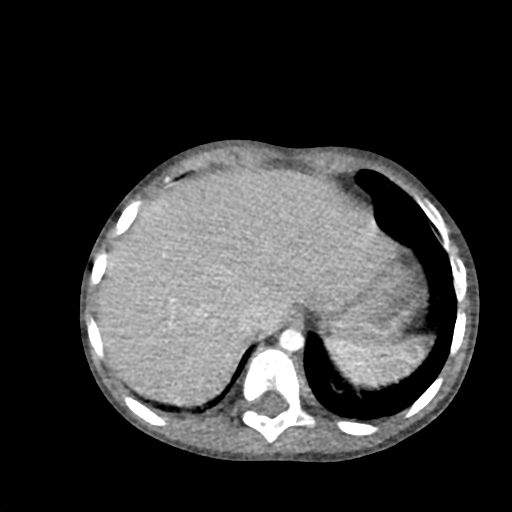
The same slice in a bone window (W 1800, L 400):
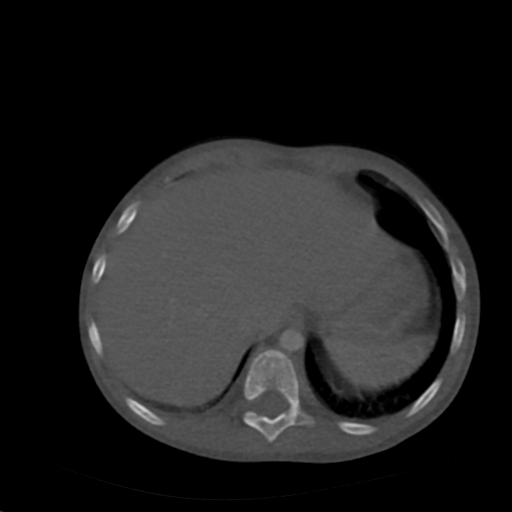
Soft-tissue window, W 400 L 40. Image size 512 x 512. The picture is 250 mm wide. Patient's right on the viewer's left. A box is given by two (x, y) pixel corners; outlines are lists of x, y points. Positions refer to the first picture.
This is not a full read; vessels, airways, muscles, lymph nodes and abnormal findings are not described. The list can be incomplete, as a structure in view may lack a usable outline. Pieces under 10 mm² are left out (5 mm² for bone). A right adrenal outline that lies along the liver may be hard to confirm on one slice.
Transverse CT slice, girl aged 5, with contrast.
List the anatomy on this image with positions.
| Label | Position |
|---|---|
| Spinal canal | (259, 392)-(282, 415) |
| Left lung | outline (363, 171) (381, 176) (386, 187) (406, 195) (424, 214) (451, 271) (455, 320) (445, 360) (435, 378) (417, 398) (393, 413) (349, 417) (333, 411) (310, 384) (304, 364) (308, 341) (311, 338) (318, 340) (319, 354) (315, 358) (331, 391) (340, 398) (363, 400) (364, 395) (374, 397) (383, 390) (399, 386) (427, 360) (438, 339) (442, 308) (440, 290) (430, 280) (418, 251) (393, 237) (379, 224) (376, 201) (357, 180) |
| Heart | (346, 194)-(373, 220) |
| Esophagus | (285, 305)-(304, 325) |
| Liver | outline (266, 168) (296, 172) (332, 187) (341, 196) (351, 216) (389, 238) (399, 249) (398, 254) (384, 264) (341, 309) (321, 314) (301, 302) (292, 303) (276, 326) (247, 337) (227, 382) (207, 401) (181, 405) (138, 393) (114, 371) (104, 347) (99, 321) (104, 279) (119, 242) (138, 213) (173, 186) (212, 173) |
| Spleen | outline (424, 335) (432, 336) (433, 341) (420, 363) (403, 377) (377, 385) (363, 385) (347, 377) (335, 364) (326, 346) (328, 338) (363, 346) (379, 346) |
| Stomach | outline (391, 262) (408, 268) (421, 288) (419, 307) (404, 330) (395, 339) (380, 344) (363, 344) (334, 335) (329, 327) (330, 318) (352, 302) (377, 273) |
| Skeleton | (88, 321)-(102, 356); (92, 254)-(106, 283); (116, 202)-(139, 233); outline (128, 397) (146, 407) (162, 419) (164, 423) (162, 425) (156, 425) (140, 417) (126, 403) (125, 399); outline (269, 349) (279, 350) (291, 361) (299, 386) (299, 408) (313, 421) (311, 424) (288, 426) (272, 441) (269, 441) (243, 419) (248, 411) (273, 419) (286, 412) (290, 407) (286, 398) (277, 389) (266, 389) (252, 400) (247, 399) (244, 394) (244, 384) (253, 359); (338, 422)-(375, 435); outline (438, 379) (441, 379) (441, 382) (433, 397) (422, 408) (408, 416) (407, 414) (415, 402); outline (422, 199) (426, 199) (441, 217) (441, 220) (447, 233) (448, 248) (445, 247) (445, 241) (441, 232) (419, 203) (419, 201); (451, 257)-(466, 300); (452, 314)-(465, 352) |
| Outer skin contour | outline (229, 138) (286, 146) (349, 146) (375, 152) (397, 162) (417, 177) (459, 227) (469, 247) (478, 283) (475, 344) (465, 375) (450, 402) (415, 433) (380, 451) (341, 461) (224, 460) (179, 449) (144, 433) (126, 420) (102, 393) (88, 365) (80, 334) (80, 290) (94, 243) (119, 202) (154, 167) (191, 146) |